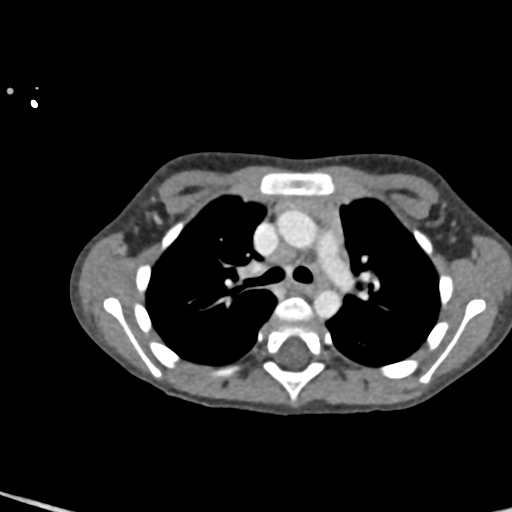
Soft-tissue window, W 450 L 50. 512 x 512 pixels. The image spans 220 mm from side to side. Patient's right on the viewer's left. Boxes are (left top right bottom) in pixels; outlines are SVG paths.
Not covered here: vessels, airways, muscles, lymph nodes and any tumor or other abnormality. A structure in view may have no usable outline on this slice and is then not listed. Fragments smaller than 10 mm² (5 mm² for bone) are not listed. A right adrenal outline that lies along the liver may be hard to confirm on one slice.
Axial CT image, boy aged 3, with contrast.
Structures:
- Spinal canal: (280 340 308 369)
- Right lung: outline M224 196L236 197L244 204H258L265 209L251 235V249L257 257L247 251L244 256L248 260L240 265L226 263L219 258L217 260L223 268L235 271V277H226L223 285L227 292L199 310L202 312L220 304L227 310L239 295L249 290L270 292L275 304L247 351L228 363L212 365L186 359L166 343L152 322L146 294L152 271L164 253L210 203Z; 25.3 cm²
- Left lung: outline M357 200H375L382 204L412 236L437 277L439 307L433 326L416 349L402 359L382 365H367L344 354L334 344L327 325L343 306L346 297L369 302L381 287L380 278L371 267L357 273L352 270L340 210Z; 21.9 cm²
- Thymus: outline M281 198H330L333 200L331 223L328 225L321 219L307 211L296 207H291L276 213V203Z; 1.7 cm²
- Esophagus: (293 279 325 298)
- Bones: outline M111 297L115 298L119 302L126 325L142 352L150 362L159 370V376H156L152 373L130 340L124 327L119 320L105 309L103 305L104 301Z; (135 304 150 331); (136 266 150 290); (150 342 177 367); (162 224 182 246); (261 173 333 194); outline M268 362L274 363L280 370L284 372L293 373L303 372L313 363L322 364L323 367L300 388L293 399L284 385L264 367V365Z; outline M285 328H300L306 332H313L317 336L319 341V352L316 354L311 351L306 342L297 333H293L287 336L279 347L274 352H271L268 349V341L270 334L272 332L282 331Z; (276 300 311 319); (325 336 331 343); (382 360 416 378); (414 231 431 252); outline M474 299L483 300L485 303V307L483 310L472 316L466 322L455 343L432 372L429 380L426 382L420 381V378L438 360L454 338L464 318L467 305Z; (428 322 447 348); (440 276 452 303)
- Skin surface: outline M214 151L292 158L384 153L406 156L428 165L487 222L510 238V337L479 364L428 399L386 411L274 415L211 407L172 396L135 376L109 356L80 324L70 298L75 262L86 244L163 165L187 154Z